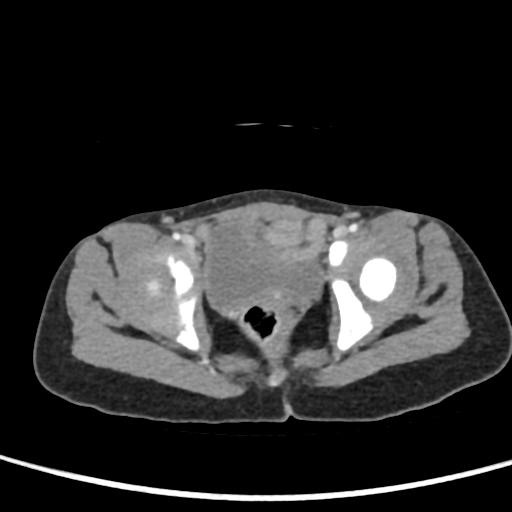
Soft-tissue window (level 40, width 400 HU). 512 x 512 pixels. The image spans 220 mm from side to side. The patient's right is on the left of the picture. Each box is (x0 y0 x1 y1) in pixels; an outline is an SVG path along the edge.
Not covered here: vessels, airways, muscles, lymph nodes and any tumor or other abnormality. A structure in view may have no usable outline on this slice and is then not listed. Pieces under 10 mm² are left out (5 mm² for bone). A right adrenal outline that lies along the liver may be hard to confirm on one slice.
Pediatric CT, axial slice, 2 y, girl, contrast given.
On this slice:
Right proximal femur: (146 279 161 296). Small intestine: (193 222 209 241); outline M236 218L321 219L327 224L326 238L322 248L314 257L303 259L275 250L250 229L234 223L233 220Z. The urinary bladder is at outline M227 225L244 228L278 254L306 264L315 276V288L301 296L265 294L233 307L214 306L207 296L208 240L215 230Z. Rectum at (241 303 290 350). Large intestine: outline M310 260L318 262L322 269L323 284L321 295L293 324L290 315L281 306L276 303L258 300L266 296H290L302 298L314 292L318 287V279L314 269L307 263Z. Left proximal femur: (359 258 396 301). The other bones are at outline M170 256L173 258L175 262L181 261L189 269L192 275L191 286L179 296L177 295L175 289L176 279L173 276L168 264V258Z; (177 298 198 349); (329 241 346 265); outline M336 280H342L347 283L353 294L360 302L362 309L370 317L371 328L346 349H341L338 346L341 319L338 301L332 286Z. Skin surface: outline M256 189L286 190L345 203L398 208L434 217L450 226L474 252L510 310V365L427 408L388 419L347 423H169L83 407L58 397L43 385L33 361L36 329L50 283L74 246L93 232L126 216Z.